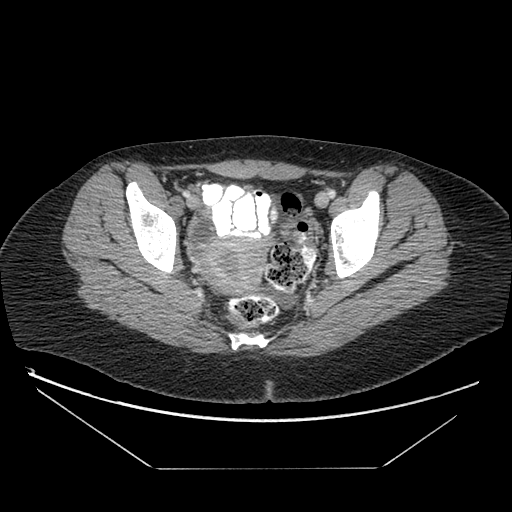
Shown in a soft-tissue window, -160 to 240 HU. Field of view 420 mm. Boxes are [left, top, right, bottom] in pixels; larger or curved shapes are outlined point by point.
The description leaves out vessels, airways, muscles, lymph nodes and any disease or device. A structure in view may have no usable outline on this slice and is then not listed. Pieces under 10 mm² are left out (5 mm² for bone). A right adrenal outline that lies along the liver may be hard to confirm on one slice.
Axial CT, female aged 13, with intravenous and oral contrast.
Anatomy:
Small bowel: outline 204,181 250,186 268,192 270,194 270,221 267,234 260,239 235,235 218,236 208,207 200,196 199,186
Large bowel: outline 283,191 293,191 304,199 309,214 316,222 318,229 318,252 315,261 305,280 289,293 277,290 264,276 265,268 271,260 270,250 281,240 283,234 284,218 278,202 278,196
Rectum: [225, 295, 279, 329]
Uterus with cervix: outline 224,237 255,240 263,245 266,254 265,264 259,283 252,290 244,293 218,293 199,275 198,260 203,251 214,240
Gonads: [188, 214, 213, 253]; outline 260,287 270,288 283,295 295,295 297,298 292,305 285,308 271,296 258,292 256,290
Bone: outline 131,182 135,182 143,196 151,204 165,212 174,222 176,245 173,266 170,272 158,269 146,260 139,250 131,224 130,210 126,197 126,190; outline 230,334 245,334 251,338 261,335 264,339 268,341 263,347 259,346 256,343 241,343 234,349 232,347 232,340 229,335; outline 371,191 376,192 379,197 378,231 372,256 358,270 341,278 336,273 335,268 331,242 331,224 334,218 342,212 360,207
Body surface (skin): outline 252,135 292,136 392,150 448,170 487,192 502,206 510,221 510,290 499,326 407,377 369,391 313,403 212,405 174,399 122,383 75,361 24,349 16,342 2,295 0,246 18,219 37,199 91,160 112,150 153,142